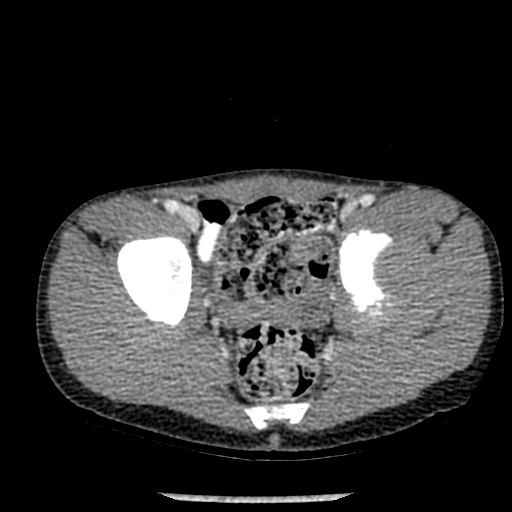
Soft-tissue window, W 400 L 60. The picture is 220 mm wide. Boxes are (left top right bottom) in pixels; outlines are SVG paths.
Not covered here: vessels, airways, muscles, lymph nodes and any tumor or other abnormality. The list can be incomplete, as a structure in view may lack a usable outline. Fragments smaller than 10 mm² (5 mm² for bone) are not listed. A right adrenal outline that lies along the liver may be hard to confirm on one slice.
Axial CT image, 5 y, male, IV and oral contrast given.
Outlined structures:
Small bowel: outline M203 197L220 198L232 206V210L221 230L213 255L208 264L204 263L200 259L197 252V243L201 232L202 218L193 203L195 200Z
Large bowel: outline M268 193L290 199L329 197L337 203L336 223L330 234L335 254L332 308L329 322L323 328L311 329L264 319L230 330L216 316L211 293L212 267L223 230L236 206Z
Rectum: outline M260 322L296 327L308 332L315 340L320 371L317 383L306 396L292 401L254 402L240 394L234 367L236 339L244 329Z
Bone: outline M157 238L177 240L183 245L190 259L189 300L183 317L174 326L148 318L127 292L118 270V254L127 243L138 239L150 241Z; outline M303 403H307L309 406L305 410L298 422L292 423L288 418H277L270 416L263 420L266 423V425L262 428L256 427L245 411L246 409L262 407L268 414H271L275 407L278 409H282L287 404Z; outline M362 230H367L371 234L377 235L384 233L390 238V241L377 253L372 262V279L384 295L382 299L376 300L363 311H360L358 309L359 306L352 298L354 294L348 292L343 286L339 251L342 242L349 235L354 234L358 236Z
Body surface (skin): outline M260 168L306 169L420 183L454 196L483 220L499 253L503 314L488 361L475 386L459 405L408 429L370 441L317 452L252 453L179 441L110 421L73 404L56 388L44 368L38 348L36 294L44 254L62 222L88 200L111 191Z